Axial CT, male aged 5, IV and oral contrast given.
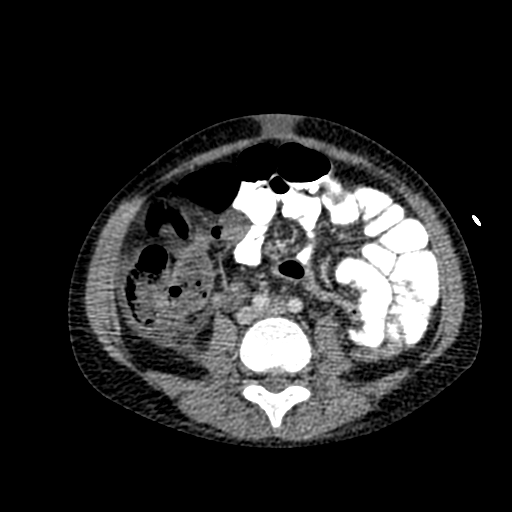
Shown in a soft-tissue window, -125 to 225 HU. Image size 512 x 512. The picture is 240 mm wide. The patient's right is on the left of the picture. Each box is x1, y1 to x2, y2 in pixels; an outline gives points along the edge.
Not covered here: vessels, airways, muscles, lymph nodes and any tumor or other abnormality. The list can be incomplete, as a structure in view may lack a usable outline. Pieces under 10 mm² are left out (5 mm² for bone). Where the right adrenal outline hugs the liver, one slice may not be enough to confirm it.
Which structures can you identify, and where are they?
Small intestine: outline [274, 176, 295, 184, 315, 183, 328, 176, 351, 188, 365, 184, 389, 195, 408, 216, 424, 226, 437, 263, 438, 303, 416, 350, 387, 360, 380, 345, 355, 345, 348, 338, 350, 328, 359, 330, 363, 326, 360, 295, 354, 289, 341, 285, 334, 271, 344, 256, 357, 256, 360, 247, 368, 240, 356, 223, 344, 227, 322, 222, 313, 256, 306, 263, 296, 254, 306, 241, 304, 228, 295, 221, 276, 215, 263, 245, 260, 268, 251, 269, 236, 263, 232, 250, 237, 243, 220, 241, 209, 248, 213, 289, 205, 306, 193, 315, 183, 316, 166, 304, 171, 272, 180, 254, 218, 224, 244, 183, 270, 181]
Large intestine: outline [278, 138, 299, 140, 323, 150, 332, 159, 331, 169, 322, 177, 308, 182, 291, 182, 275, 171, 266, 179, 242, 180, 238, 191, 213, 224, 187, 242, 175, 256, 167, 271, 159, 318, 152, 324, 135, 320, 124, 299, 123, 275, 140, 218, 151, 196, 169, 180, 218, 156, 251, 142]; outline [286, 257, 293, 257, 307, 266, 313, 273, 316, 282, 324, 290, 345, 296, 354, 301, 359, 308, 359, 319, 357, 321, 353, 321, 348, 316, 346, 311, 337, 303, 320, 301, 301, 286, 278, 278, 274, 274, 272, 267, 278, 260]; x1=351 y1=346 x2=380 y2=364
Bones: outline [268, 318, 286, 319, 294, 323, 305, 336, 311, 354, 308, 361, 300, 369, 289, 371, 278, 365, 256, 371, 243, 362, 240, 356, 240, 348, 247, 332, 255, 324]; outline [249, 385, 261, 386, 268, 392, 273, 394, 282, 392, 290, 386, 301, 386, 309, 392, 309, 395, 304, 400, 298, 401, 293, 404, 281, 417, 279, 425, 275, 427, 273, 426, 265, 410, 256, 402, 249, 400, 243, 394, 244, 389]
Skin surface: outline [266, 113, 306, 115, 337, 122, 396, 154, 438, 195, 460, 230, 471, 257, 481, 304, 481, 335, 473, 361, 453, 383, 422, 407, 367, 435, 323, 445, 280, 449, 244, 447, 203, 439, 147, 419, 102, 395, 85, 378, 72, 351, 67, 313, 70, 279, 84, 238, 107, 202, 139, 171, 190, 135, 224, 120]